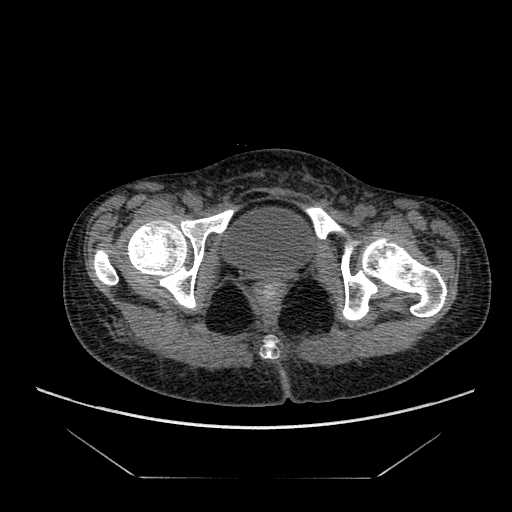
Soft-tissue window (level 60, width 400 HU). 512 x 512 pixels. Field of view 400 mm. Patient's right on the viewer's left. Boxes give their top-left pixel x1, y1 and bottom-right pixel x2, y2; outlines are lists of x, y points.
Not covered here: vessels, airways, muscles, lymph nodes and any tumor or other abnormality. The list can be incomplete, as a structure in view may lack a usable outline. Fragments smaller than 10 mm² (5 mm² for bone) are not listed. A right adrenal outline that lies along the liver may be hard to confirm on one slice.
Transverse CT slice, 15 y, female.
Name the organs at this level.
Urinary bladder, rectum, right proximal femur and left proximal femur.
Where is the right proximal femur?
At x1=94 y1=251 x2=118 y2=284; outline [157, 220, 165, 220, 175, 226, 182, 234, 186, 243, 186, 254, 181, 266, 168, 274, 148, 274, 140, 271, 132, 264, 127, 253, 128, 243, 133, 234, 144, 224].
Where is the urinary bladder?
Outline [266, 206, 278, 206, 293, 211, 311, 229, 314, 250, 303, 265, 286, 271, 251, 270, 238, 267, 224, 257, 223, 240, 234, 222, 245, 212].
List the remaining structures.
Rectum: x1=252 y1=278 x2=284 y2=320
Left proximal femur: outline [380, 239, 395, 242, 416, 262, 439, 274, 446, 289, 446, 296, 441, 307, 434, 314, 428, 316, 413, 314, 409, 309, 410, 306, 421, 300, 415, 292, 393, 287, 364, 270, 362, 258, 365, 250]
Other bones: outline [227, 210, 231, 210, 232, 213, 225, 228, 219, 233, 212, 231, 205, 237, 203, 255, 193, 284, 195, 305, 193, 307, 186, 307, 160, 283, 160, 280, 165, 275, 177, 271, 182, 266, 187, 271, 193, 266, 194, 249, 186, 242, 179, 228, 181, 224, 187, 220, 206, 218]; x1=266 y1=342 x2=273 y2=347; x1=266 y1=351 x2=271 y2=357; outline [310, 208, 320, 208, 323, 210, 338, 225, 340, 229, 330, 231, 323, 239, 319, 237, 316, 233, 314, 222, 307, 211]; outline [349, 241, 353, 243, 349, 255, 350, 273, 354, 275, 362, 269, 366, 273, 365, 276, 375, 285, 377, 289, 369, 297, 366, 313, 358, 319, 348, 319, 343, 314, 346, 296, 341, 265, 346, 244]
Skin surface: outline [269, 148, 312, 154, 377, 188, 442, 200, 463, 211, 481, 235, 491, 277, 489, 309, 480, 329, 404, 383, 377, 393, 325, 403, 290, 402, 268, 407, 194, 403, 136, 385, 95, 359, 76, 337, 64, 305, 64, 250, 81, 212, 102, 194, 135, 180, 188, 172, 241, 152]